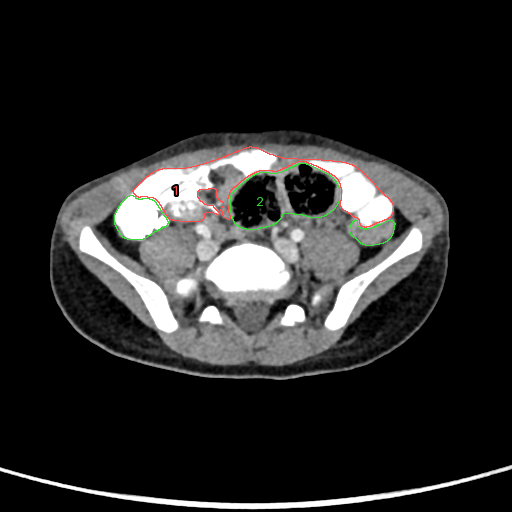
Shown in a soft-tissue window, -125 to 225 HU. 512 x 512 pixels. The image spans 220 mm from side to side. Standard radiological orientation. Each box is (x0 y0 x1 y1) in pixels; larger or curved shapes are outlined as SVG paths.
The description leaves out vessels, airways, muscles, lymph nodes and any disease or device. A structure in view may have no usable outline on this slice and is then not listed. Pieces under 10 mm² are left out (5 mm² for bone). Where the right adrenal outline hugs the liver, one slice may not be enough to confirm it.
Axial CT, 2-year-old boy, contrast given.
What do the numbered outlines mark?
1: small intestine
2: large intestine
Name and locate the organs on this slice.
Large intestine: (114 195 168 239); outline M298 163L309 164L329 174L336 181L339 201L333 210L321 217L284 213L276 223L257 229L242 228L234 223L230 212V195L241 183L256 173H276Z; (349 220 395 245). Small intestine: outline M249 146L283 158L352 164L390 199L393 212L387 219L361 226L356 217L341 208L338 180L305 161L277 171L260 170L242 180L229 193V219L222 215L223 203L216 197L214 188L197 192L201 201L213 205L219 212H206L201 221L169 219L154 198L138 197L132 191L155 170L195 166Z. Bones at outline M85 227L91 230L102 247L121 265L138 276L150 280L161 289L166 297L171 314L177 323V327L174 330L167 332L156 325L136 288L119 271L97 257L80 249V235Z; (177 279 193 293); (200 306 221 323); outline M246 243L267 248L282 261L288 278L277 289L258 288L225 291L206 276L208 267L223 252Z; (281 304 304 325); outline M414 228H416L421 234L420 248L383 269L359 295L345 323L336 329L328 328L325 322L334 308L342 286L359 275L371 270L388 258L401 245Z. The skin surface is at outline M266 129L308 130L342 140L399 164L438 192L448 214V263L439 298L422 325L398 347L370 363L344 371L289 379H226L179 373L119 357L80 334L56 301L49 271L54 225L68 196L83 184L184 138L210 131Z.